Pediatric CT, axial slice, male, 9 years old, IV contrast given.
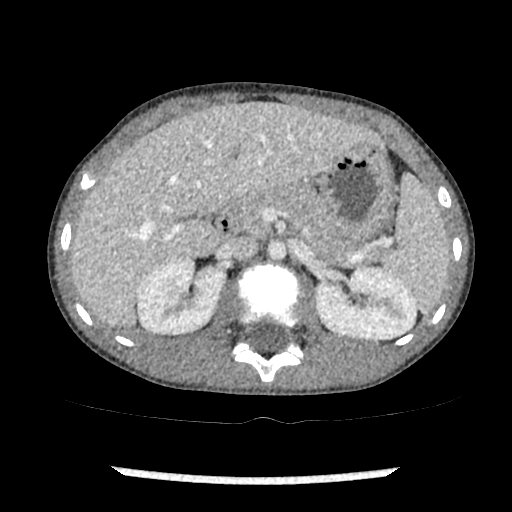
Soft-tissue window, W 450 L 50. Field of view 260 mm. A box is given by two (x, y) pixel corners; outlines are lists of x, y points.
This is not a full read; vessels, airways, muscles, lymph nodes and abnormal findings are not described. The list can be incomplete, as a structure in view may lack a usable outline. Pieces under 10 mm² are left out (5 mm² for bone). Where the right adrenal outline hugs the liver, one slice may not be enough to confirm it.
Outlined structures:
[{"structure": "liver", "location": ["outline (243, 102) (290, 105) (369, 128) (382, 138) (386, 149) (372, 142) (356, 143) (310, 175) (245, 193) (205, 214) (202, 218) (219, 236) (216, 248) (206, 256) (173, 255) (152, 267) (137, 286) (135, 323) (132, 326) (116, 326) (102, 321) (82, 299) (73, 274) (76, 232) (87, 198) (122, 153) (155, 128) (193, 112)"]},
{"structure": "right kidney", "location": ["outline (176, 257) (191, 259) (195, 273) (206, 266) (217, 266) (225, 272) (226, 279) (213, 314) (202, 327) (175, 335) (154, 333) (143, 327) (138, 318) (137, 293) (150, 271)"]},
{"structure": "duodenum", "location": ["(215, 215)-(234, 236)"]},
{"structure": "pancreas", "location": ["outline (290, 183) (313, 187) (341, 234) (347, 240) (364, 243) (359, 251) (349, 257) (351, 267) (333, 265) (318, 256) (309, 245) (309, 229) (304, 227) (298, 230) (279, 209) (264, 207) (261, 210) (263, 220) (269, 224) (268, 230) (263, 233) (239, 229) (226, 211) (227, 204) (233, 200)", "(360, 246)-(387, 264)"]},
{"structure": "spinal canal", "location": ["outline (263, 321) (274, 322) (285, 330) (286, 335) (283, 343) (274, 350) (259, 349) (255, 347) (248, 338) (249, 329) (254, 324)"]},
{"structure": "left kidney", "location": ["outline (365, 266) (389, 270) (399, 276) (409, 288) (415, 300) (416, 316) (412, 327) (404, 334) (383, 340) (352, 338) (340, 335) (322, 323) (315, 303) (316, 286) (322, 281) (332, 282) (344, 293) (349, 305) (364, 308) (371, 298) (352, 287) (350, 276) (356, 269)"]},
{"structure": "stomach", "location": ["outline (361, 143) (375, 145) (387, 156) (394, 177) (395, 203) (393, 215) (385, 229) (370, 239) (357, 241) (346, 237) (335, 221) (322, 196) (319, 177) (324, 167) (334, 158)"]},
{"structure": "spleen", "location": ["outline (405, 171) (414, 175) (431, 197) (441, 218) (448, 246) (445, 288) (428, 313) (420, 310) (407, 281) (380, 263) (384, 253) (399, 245) (394, 228) (400, 202) (401, 179)"]},
{"structure": "bones", "location": ["(60, 223)-(71, 249)", "(76, 304)-(92, 324)", "(80, 173)-(95, 189)", "(115, 336)-(133, 346)", "outline (240, 343) (247, 344) (254, 353) (258, 354) (265, 360) (269, 360) (276, 354) (286, 351) (291, 344) (298, 347) (303, 355) (299, 359) (300, 362) (298, 364) (281, 366) (275, 372) (273, 379) (266, 382) (262, 380) (257, 370) (251, 364) (236, 361) (233, 350)", "outline (266, 264) (278, 265) (287, 269) (297, 280) (298, 293) (296, 301) (290, 308) (291, 318) (296, 321) (291, 326) (274, 318) (269, 313) (257, 316) (255, 319) (244, 320) (244, 317) (249, 312) (249, 306) (239, 295) (238, 281) (249, 268)", "(396, 334)-(412, 345)", "(431, 304)-(445, 323)", "(437, 187)-(451, 207)", "(452, 238)-(462, 260)"]},
{"structure": "skin surface", "location": ["outline (220, 82) (305, 86) (379, 104) (403, 119) (455, 180) (473, 230) (473, 271) (467, 297) (446, 334) (396, 375) (364, 389) (312, 395) (245, 395) (179, 389) (146, 380) (104, 359) (88, 347) (65, 320) (50, 284) (48, 236) (56, 204) (73, 170) (123, 117) (144, 102) (180, 88)"]}]